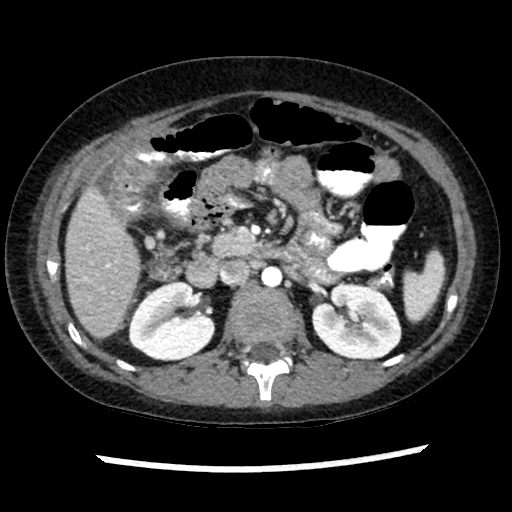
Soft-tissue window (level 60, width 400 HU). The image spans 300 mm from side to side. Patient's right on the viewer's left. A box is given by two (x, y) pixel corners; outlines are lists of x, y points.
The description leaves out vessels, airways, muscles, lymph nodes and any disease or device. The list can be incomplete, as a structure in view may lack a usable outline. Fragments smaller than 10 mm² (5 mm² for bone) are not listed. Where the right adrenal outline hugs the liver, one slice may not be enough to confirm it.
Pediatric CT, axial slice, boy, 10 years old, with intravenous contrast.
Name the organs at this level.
Spinal canal, liver, spleen, pancreas, duodenum, small intestine, large intestine, right kidney and left kidney.
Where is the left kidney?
Outline (344, 283) (367, 286) (381, 292) (393, 308) (399, 321) (401, 337) (396, 346) (382, 357) (344, 357) (331, 350) (315, 331) (312, 312) (317, 304) (328, 302) (337, 314) (348, 313) (346, 305) (337, 307) (330, 297) (332, 289).
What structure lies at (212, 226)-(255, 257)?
Pancreas.
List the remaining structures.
Spinal canal: (249, 339)-(277, 361)
Liver: outline (92, 185) (98, 188) (130, 236) (140, 260) (139, 275) (125, 313) (116, 330) (103, 338) (92, 336) (74, 313) (64, 267) (70, 216) (82, 192)
Spleen: (403, 249)-(444, 323)
Duodenum: (184, 251)-(219, 289); (243, 242)-(293, 261)
Small intestine: outline (220, 112) (243, 114) (253, 126) (253, 144) (232, 152) (251, 160) (256, 159) (263, 145) (272, 145) (281, 148) (285, 157) (304, 154) (312, 166) (316, 155) (326, 146) (363, 141) (382, 148) (399, 162) (399, 177) (373, 181) (355, 197) (340, 199) (326, 191) (322, 195) (326, 217) (344, 226) (323, 261) (331, 272) (347, 274) (343, 278) (327, 286) (305, 277) (292, 266) (295, 248) (288, 240) (294, 234) (297, 214) (289, 204) (260, 183) (252, 182) (245, 188) (233, 189) (248, 197) (253, 206) (234, 214) (217, 229) (184, 233) (156, 215) (141, 216) (129, 225) (121, 221) (112, 205) (111, 194) (117, 166) (126, 150) (150, 134)
Large intestine: (145, 242)-(182, 282); outline (262, 95) (294, 100) (325, 110) (361, 127) (364, 136) (357, 140) (301, 149) (266, 143) (259, 139) (247, 113) (251, 101); outline (393, 179) (405, 180) (412, 187) (416, 209) (393, 248) (390, 261) (395, 265) (394, 286) (392, 290) (385, 291) (366, 283) (372, 274) (370, 272) (335, 271) (329, 268) (325, 260) (340, 242) (359, 230) (362, 200) (370, 187)
Right kidney: outline (176, 281) (187, 283) (192, 288) (192, 296) (190, 301) (177, 308) (173, 315) (186, 320) (200, 313) (206, 314) (214, 322) (214, 332) (210, 340) (191, 355) (178, 359) (154, 359) (130, 341) (130, 322) (140, 303) (150, 293)
Skeleton: (47, 261)-(57, 274); (68, 324)-(81, 343); (118, 360)-(133, 370); outline (287, 357) (291, 361) (291, 364) (287, 365) (288, 371) (286, 373) (279, 373) (275, 376) (271, 385) (270, 398) (268, 400) (261, 399) (257, 380) (254, 376) (247, 372) (249, 365) (251, 363) (269, 365) (280, 359) (285, 362) (285, 358); (384, 355)-(402, 365); (448, 296)-(456, 310)
Outer skin contour: outline (214, 56) (314, 58) (385, 78) (405, 88) (434, 110) (477, 166) (491, 196) (499, 229) (499, 273) (493, 304) (480, 334) (464, 355) (440, 377) (400, 403) (342, 421) (225, 427) (152, 419) (116, 411) (79, 394) (40, 357) (20, 327) (2, 273) (1, 249) (14, 197) (41, 147) (77, 107) (108, 86) (158, 66)